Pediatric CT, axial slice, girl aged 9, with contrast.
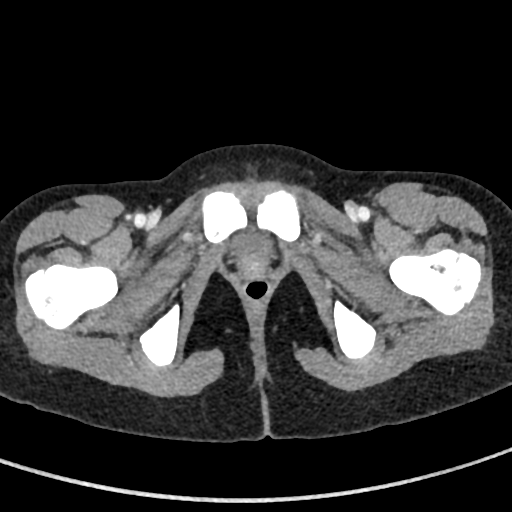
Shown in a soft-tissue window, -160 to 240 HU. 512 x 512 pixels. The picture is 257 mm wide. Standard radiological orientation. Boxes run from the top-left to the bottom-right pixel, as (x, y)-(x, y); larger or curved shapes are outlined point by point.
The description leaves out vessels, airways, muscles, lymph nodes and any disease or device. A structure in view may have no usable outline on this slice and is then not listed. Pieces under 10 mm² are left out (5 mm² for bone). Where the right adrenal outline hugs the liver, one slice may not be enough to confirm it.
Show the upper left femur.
Outline (445, 249) (452, 249) (475, 259) (479, 264) (480, 273) (470, 301) (451, 314) (445, 314) (425, 299) (400, 289) (389, 275) (391, 263) (400, 256) (427, 257); area 10.4 cm².
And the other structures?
Upper right femur: outline (53, 264) (75, 268) (96, 266) (107, 268) (117, 277) (118, 291) (107, 302) (81, 313) (65, 327) (53, 327) (36, 315) (26, 292) (28, 277); area 10.7 cm²
Bladder: (231, 231)-(275, 262); area 2.9 cm²
Rectum: (243, 278)-(270, 300); area 1.3 cm²
Remaining bones: (140, 305)-(179, 366); (203, 191)-(247, 242); (257, 190)-(299, 241); (334, 301)-(375, 358)
Body surface (skin): outline (240, 144) (290, 146) (336, 166) (355, 170) (455, 174) (480, 184) (509, 203) (510, 388) (431, 417) (354, 436) (268, 439) (216, 445) (166, 443) (117, 434) (2, 399) (1, 215) (47, 188) (157, 178) (197, 154)